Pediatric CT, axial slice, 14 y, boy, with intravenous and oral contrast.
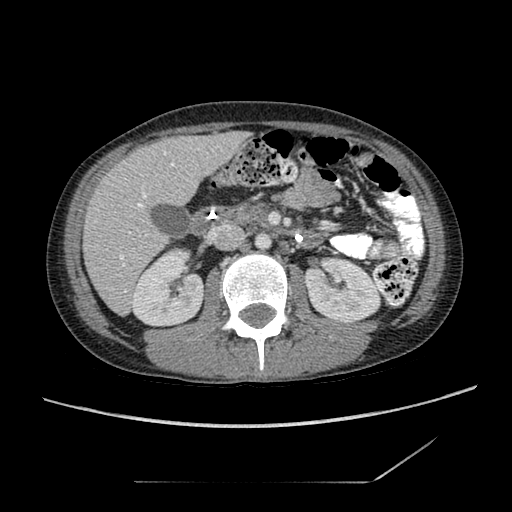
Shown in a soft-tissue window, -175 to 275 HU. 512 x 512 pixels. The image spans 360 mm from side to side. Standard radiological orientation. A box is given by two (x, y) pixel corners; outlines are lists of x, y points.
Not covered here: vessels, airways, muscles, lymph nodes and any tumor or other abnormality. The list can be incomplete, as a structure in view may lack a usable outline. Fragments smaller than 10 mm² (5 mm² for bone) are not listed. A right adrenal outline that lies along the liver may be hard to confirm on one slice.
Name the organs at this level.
Liver, right kidney, gallbladder, duodenum, large bowel, vertebral canal, small bowel and left kidney.
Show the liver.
Outline (229, 131) (252, 133) (230, 159) (200, 181) (187, 203) (159, 201) (150, 206) (149, 220) (169, 240) (137, 276) (129, 312) (122, 317) (118, 315) (96, 289) (83, 256) (84, 219) (99, 182) (122, 159) (159, 140); area 66.1 cm².
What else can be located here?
Right kidney: outline (178, 248) (189, 248) (191, 251) (186, 263) (189, 272) (197, 274) (203, 284) (201, 305) (186, 321) (167, 326) (145, 324) (132, 312) (133, 293) (138, 279) (158, 257); area 20.7 cm²
Gallbladder: (150, 204)-(190, 238); area 5.5 cm²
Duodenum: outline (207, 206) (235, 206) (267, 219) (268, 223) (273, 226) (279, 226) (286, 230) (295, 228) (310, 229) (318, 232) (322, 236) (323, 243) (313, 248) (299, 248) (294, 245) (295, 239) (291, 235) (263, 228) (244, 227) (232, 222) (213, 225) (208, 229) (205, 235) (191, 233) (189, 227) (193, 215) (200, 208); area 10.5 cm²
Large bowel: outline (275, 128) (285, 129) (295, 137) (291, 159) (296, 170) (291, 181) (267, 188) (220, 186) (213, 181) (214, 176) (230, 162) (245, 142); (372, 257)-(418, 309); area 25.9 cm²
Vertebral canal: (242, 305)-(272, 326)
Small bowel: outline (315, 134) (354, 140) (364, 151) (381, 155) (394, 167) (419, 208) (424, 244) (423, 256) (419, 260) (408, 255) (361, 260) (340, 252) (330, 244) (330, 236) (350, 231) (365, 231) (373, 240) (396, 236) (386, 212) (377, 201) (378, 190) (348, 158) (331, 167) (342, 180) (341, 200) (337, 203) (323, 208) (293, 210) (278, 205) (270, 198) (296, 179) (300, 172) (296, 151) (304, 138); area 43.9 cm²
Left kidney: outline (325, 258) (347, 260) (368, 275) (379, 294) (379, 306) (375, 312) (356, 321) (343, 322) (323, 315) (312, 305) (308, 296) (306, 271) (313, 265) (317, 265) (321, 271) (324, 268) (320, 260); area 18.0 cm²
Bone: outline (249, 254) (267, 256) (275, 260) (282, 267) (287, 282) (283, 309) (286, 320) (278, 334) (268, 336) (264, 340) (262, 369) (260, 369) (256, 341) (251, 337) (238, 335) (231, 327) (224, 327) (231, 315) (221, 292) (224, 274) (235, 261) with a hole (260, 302) (276, 310) (275, 317) (262, 328) (252, 327) (238, 317) (238, 312) (242, 308)
Body surface (skin): outline (230, 100) (291, 102) (341, 112) (397, 139) (430, 168) (443, 187) (457, 220) (463, 268) (449, 313) (419, 347) (385, 363) (342, 375) (304, 381) (215, 385) (151, 377) (118, 369) (93, 355) (71, 333) (50, 293) (46, 248) (56, 206) (72, 174) (96, 150) (147, 120) (185, 106)